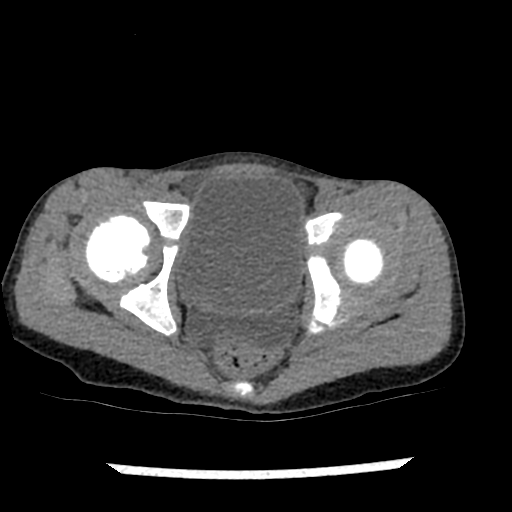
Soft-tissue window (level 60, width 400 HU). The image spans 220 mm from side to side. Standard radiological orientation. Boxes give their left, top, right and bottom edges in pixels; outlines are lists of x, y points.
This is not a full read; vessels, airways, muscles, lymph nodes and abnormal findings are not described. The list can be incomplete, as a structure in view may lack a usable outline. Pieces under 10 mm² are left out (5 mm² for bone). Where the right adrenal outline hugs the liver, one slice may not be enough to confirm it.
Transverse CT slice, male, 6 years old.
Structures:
[{"structure": "urinary bladder", "location": ["outline (254, 176) (286, 180) (297, 189) (303, 200) (301, 293) (291, 305) (263, 314) (224, 315) (194, 309) (180, 297) (177, 280) (195, 194) (203, 184) (217, 178)"]},
{"structure": "rectum", "location": ["outline (222, 330) (230, 330) (256, 346) (278, 347) (282, 350) (281, 358) (273, 369) (263, 375) (249, 379) (230, 377) (217, 367) (212, 357) (216, 336)"]},
{"structure": "right femoral head", "location": ["outline (117, 214) (134, 217) (147, 229) (150, 242) (142, 250) (148, 257) (145, 266) (140, 271) (133, 274) (127, 273) (120, 281) (111, 283) (96, 277) (91, 272) (85, 252) (94, 227)"]},
{"structure": "left femoral head", "location": ["outline (359, 238) (374, 241) (379, 246) (383, 255) (384, 263) (380, 276) (376, 280) (367, 284) (356, 283) (349, 279) (343, 266) (343, 252) (345, 246) (350, 241)"]},
{"structure": "other bones", "location": ["outline (165, 246) (177, 247) (166, 288) (168, 306) (175, 324) (175, 330) (168, 335) (154, 329) (120, 305) (122, 296) (140, 284) (149, 283) (159, 274) (163, 265) (163, 248)", "outline (145, 201) (185, 204) (189, 207) (187, 221) (176, 239) (169, 238) (161, 234) (158, 226) (150, 219) (146, 212) (145, 206) (143, 204)", "left=236, top=383, right=251, bottom=394", "outline (335, 212) (339, 213) (341, 217) (334, 222) (332, 226) (333, 230) (328, 238) (325, 241) (318, 244) (315, 242) (312, 244) (309, 243) (308, 232) (306, 229) (307, 222) (321, 215)", "outline (312, 256) (318, 256) (325, 260) (330, 274) (340, 290) (338, 295) (340, 302) (332, 319) (334, 323) (329, 325) (315, 319) (313, 321) (315, 324) (321, 327) (319, 331) (315, 332) (310, 329) (314, 318) (313, 310) (315, 305) (313, 282) (308, 268) (308, 261)"]},
{"structure": "skin surface", "location": ["outline (224, 150) (267, 154) (349, 179) (389, 180) (422, 196) (443, 221) (457, 260) (465, 327) (455, 358) (438, 375) (417, 385) (307, 411) (256, 415) (182, 405) (136, 391) (93, 385) (33, 351) (16, 336) (1, 306) (4, 302) (1, 269) (10, 257) (30, 210) (49, 188) (92, 168) (152, 169)"]}]